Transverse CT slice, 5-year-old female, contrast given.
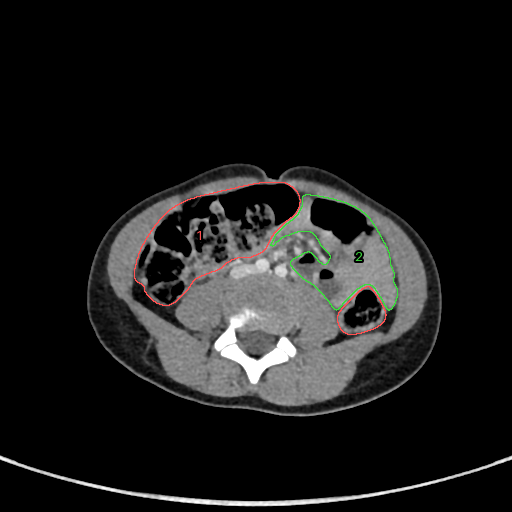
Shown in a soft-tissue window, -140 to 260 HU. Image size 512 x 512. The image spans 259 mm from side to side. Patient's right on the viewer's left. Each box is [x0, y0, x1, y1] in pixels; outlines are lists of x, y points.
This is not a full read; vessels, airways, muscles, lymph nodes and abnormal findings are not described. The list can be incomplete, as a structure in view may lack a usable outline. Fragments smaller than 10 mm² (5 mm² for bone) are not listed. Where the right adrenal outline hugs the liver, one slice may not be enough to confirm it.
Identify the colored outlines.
1: large intestine
2: small intestine
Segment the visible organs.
| Label | Position |
|---|---|
| Small intestine | outline 305,194 346,202 370,218 387,247 394,272 397,297 391,309 386,308 369,284 358,288 338,309 334,309 290,265 293,258 307,251 323,264 328,261 329,254 311,232 298,231 270,245 275,234 298,213; 20.5 cm² |
| Large intestine | outline 259,182 285,182 297,191 300,199 296,213 273,234 266,248 251,257 232,259 221,268 196,278 169,305 153,301 135,280 134,268 140,248 158,220 187,199; [337, 286, 386, 334]; 33.7 cm² |
| Bones | outline 248,311 252,315 234,330 237,346 248,357 259,360 273,350 282,338 287,339 295,350 293,355 285,361 267,367 255,382 250,380 241,364 224,356 215,347 216,341 229,327 231,319 |
| Skin surface | outline 235,163 255,166 274,176 298,166 327,170 395,212 418,233 437,269 441,315 428,357 407,381 376,399 348,409 319,415 278,415 216,407 178,397 128,370 101,344 88,316 87,287 94,255 106,232 126,211 149,196 211,168 |